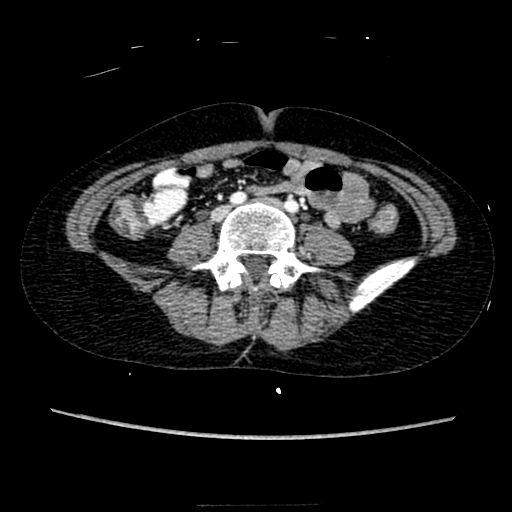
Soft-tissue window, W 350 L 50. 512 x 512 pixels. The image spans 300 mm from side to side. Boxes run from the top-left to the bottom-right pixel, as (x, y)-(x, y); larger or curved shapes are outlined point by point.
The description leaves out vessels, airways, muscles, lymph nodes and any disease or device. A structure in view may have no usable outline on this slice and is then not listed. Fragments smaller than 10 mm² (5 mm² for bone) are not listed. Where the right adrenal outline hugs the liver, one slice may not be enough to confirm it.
Pediatric CT, axial slice, girl, 12 years old, IV and oral contrast given.
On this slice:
[{"structure": "large intestine", "location": ["(108, 194)-(149, 240)", "(369, 204)-(398, 235)"]},
{"structure": "small intestine", "location": ["outline (195, 163) (211, 163) (214, 171) (208, 177) (193, 177) (186, 188) (186, 203) (168, 219) (156, 227) (152, 226) (146, 214) (143, 201) (152, 189) (154, 177) (166, 168) (187, 166)", "outline (260, 149) (275, 150) (300, 161) (318, 161) (358, 174) (368, 183) (369, 197) (375, 202) (373, 211) (361, 221) (342, 222) (339, 227) (333, 228) (324, 220) (325, 211) (312, 207) (304, 195) (295, 192) (257, 196) (250, 194) (247, 190) (249, 186) (273, 185) (290, 179) (281, 171) (244, 165) (225, 167) (222, 164) (229, 158) (243, 158)"]},
{"structure": "bones", "location": ["outline (255, 203) (263, 204) (289, 219) (293, 228) (293, 242) (287, 249) (311, 270) (302, 272) (287, 285) (275, 286) (270, 281) (269, 269) (276, 258) (270, 253) (242, 253) (236, 258) (243, 267) (240, 282) (236, 286) (223, 289) (212, 271) (200, 266) (218, 252) (220, 233) (228, 215) (241, 206)", "outline (406, 262) (411, 263) (411, 266) (406, 272) (385, 287) (361, 307) (358, 309) (352, 308) (351, 304) (356, 297) (363, 298) (369, 293) (362, 286) (366, 279) (377, 271) (391, 264) (403, 264)"]},
{"structure": "skin surface", "location": ["outline (220, 102) (241, 102) (268, 110) (307, 106) (356, 118) (406, 144) (469, 194) (487, 222) (495, 267) (487, 304) (465, 336) (436, 359) (408, 371) (378, 377) (310, 377) (255, 368) (187, 371) (116, 361) (87, 353) (50, 329) (30, 306) (20, 278) (22, 241) (40, 201) (65, 176) (127, 138) (181, 112)"]}]